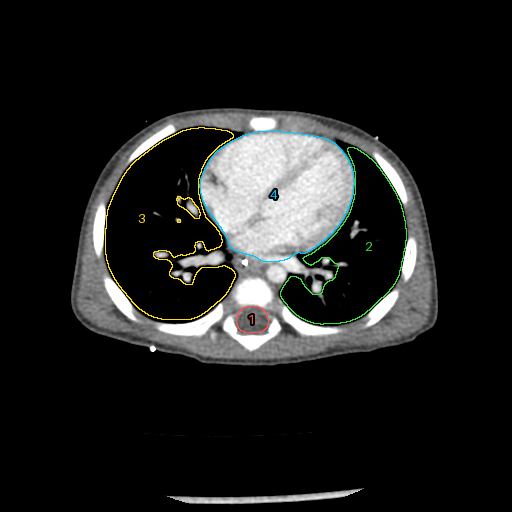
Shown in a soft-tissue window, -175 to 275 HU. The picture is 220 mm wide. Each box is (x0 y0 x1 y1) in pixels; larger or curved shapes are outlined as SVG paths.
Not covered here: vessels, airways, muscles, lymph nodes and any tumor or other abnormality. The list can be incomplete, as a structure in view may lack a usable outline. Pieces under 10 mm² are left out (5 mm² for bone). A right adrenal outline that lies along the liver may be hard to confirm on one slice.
CT, axial slice, male under 2 years old, contrast-enhanced.
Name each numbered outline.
1: vertebral canal
2: left lung
3: right lung
4: heart
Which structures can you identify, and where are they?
| Organ or tissue | Where |
|---|---|
| Vertebral canal | (236 306 268 332) |
| Right lung | outline M198 127L227 130L233 134L207 158L198 179L203 211L219 231L221 245L208 251L198 241L193 253L173 257L168 251L159 250L153 255L169 260L172 264L169 274L186 284L192 283L201 267L225 265L234 271L235 277L226 294L201 315L191 319H161L139 309L118 285L108 267L105 254L107 209L122 176L136 159L162 140L182 130Z with a hole M178 196L192 200L199 210L198 218L177 203Z |
| Left lung | outline M348 147L357 148L371 158L395 191L405 220V248L395 283L369 310L346 322L313 323L296 315L283 301L280 291L290 276H296L313 294H319L324 284L335 276L338 265L328 257H322L311 265L302 258L324 244L350 211L355 193V172Z |
| Heart | outline M258 131L293 132L326 138L342 150L353 171L352 198L339 225L311 250L279 261H262L231 248L205 206L199 187L204 168L217 150L242 135Z |
| Esophagus | (235 255 261 273) |
| Bone | (93 204 105 255); (104 278 135 319); outline M169 125H171L174 128V130L171 133L158 140L131 160L130 159L131 155L141 144Z; outline M220 304L222 306L221 317L211 324L205 332L200 335H179L165 332L159 329V326L162 324H186L199 320L212 312Z; outline M229 316L232 318L234 325L236 327V333L239 335L267 334L268 329L274 319L277 321L280 328L275 335L255 349L250 350L224 329V322Z; (235 279 271 306); (252 119 275 129); outline M284 307L293 316L302 322L322 328H334L337 331L334 333L317 335L303 334L285 320L282 315V309Z; (367 291 397 325); outline M375 154H378L383 158L399 176L406 192L407 200L405 202H403L393 184L380 166L374 155Z; (402 238 416 279) |
| Body surface (skin) | outline M230 108L293 110L338 120L374 138L405 167L423 208L437 280L435 316L421 334L390 347L297 363L224 365L107 337L80 320L72 303L78 242L86 209L110 161L135 136L157 122L180 114Z |